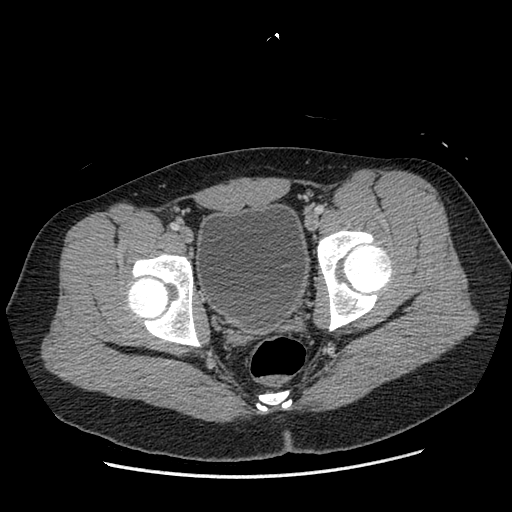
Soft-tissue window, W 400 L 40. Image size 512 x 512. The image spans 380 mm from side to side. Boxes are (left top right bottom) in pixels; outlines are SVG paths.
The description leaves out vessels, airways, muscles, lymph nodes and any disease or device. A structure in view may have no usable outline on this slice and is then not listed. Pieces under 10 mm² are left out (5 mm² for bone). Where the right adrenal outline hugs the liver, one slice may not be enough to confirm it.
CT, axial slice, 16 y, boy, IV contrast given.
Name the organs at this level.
Urinary bladder, rectum, right femoral head and left femoral head.
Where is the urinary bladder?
Outline M274 205L287 207L297 218L306 253V278L297 304L280 323L263 331H251L227 319L207 298L198 275L200 233L209 216Z.
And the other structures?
- Rectum: outline M284 332L297 334L307 342L309 347L307 369L296 381L285 387L270 388L255 384L249 379L244 368L246 352L260 338Z
- Right femoral head: (129 279 166 316)
- Left femoral head: (345 245 391 293)
- Other bones: outline M161 255L180 256L189 262L192 277L191 316L199 343L197 346L158 337L151 333L144 323L147 320L151 321L162 317L172 302L179 298L178 288L174 283L165 282L160 277L151 274L134 275L133 268L138 260L152 259Z; (256 403 267 411); (259 391 288 404); (282 400 291 408); outline M339 231L365 232L372 239L368 243L356 244L336 261L333 273L334 279L338 284L343 283L358 294L374 295L376 299L373 306L364 314L331 330L329 328L331 319L330 298L318 259V246L321 240Z
- Skin surface: outline M268 146L310 148L372 158L426 160L446 170L462 186L511 261L510 293L499 332L472 390L458 403L417 427L361 449L324 455L289 454L230 466L141 453L63 421L32 379L8 317V303L39 231L64 208L170 164L209 154Z